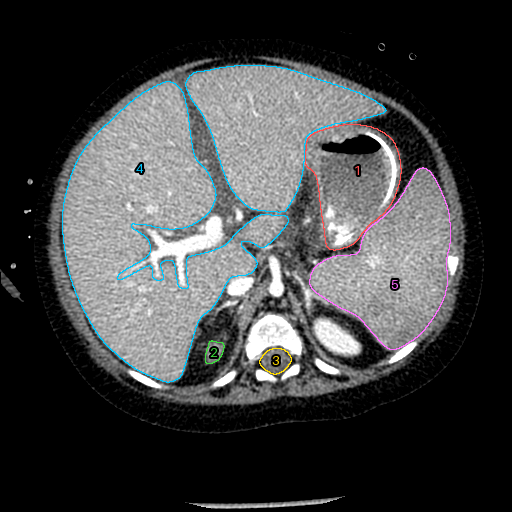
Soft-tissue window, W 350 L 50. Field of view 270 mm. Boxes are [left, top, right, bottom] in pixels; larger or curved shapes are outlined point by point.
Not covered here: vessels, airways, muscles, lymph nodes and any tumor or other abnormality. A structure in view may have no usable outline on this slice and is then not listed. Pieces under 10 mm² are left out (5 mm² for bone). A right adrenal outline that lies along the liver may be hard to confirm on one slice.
Axial CT, male, 2 years old, contrast-enhanced.
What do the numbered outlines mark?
1: stomach
2: right kidney
3: spinal canal
4: liver
5: spleen
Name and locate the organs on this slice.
| Structure | Location |
|---|---|
| Liver | outline 165,81 175,83 183,92 193,152 212,180 215,200 204,217 187,227 168,229 133,223 131,226 148,239 150,252 117,278 150,265 152,276 160,280 163,278 160,263 172,260 177,283 186,288 188,256 224,245 260,214 285,215 288,218 285,227 266,246 241,242 255,258 256,267 251,273 228,280 215,304 197,323 182,374 169,382 135,369 99,337 72,285 62,234 62,210 68,181 85,146 130,101; outline 234,65 265,65 294,70 359,92 386,110 310,133 305,139 299,186 286,210 252,209 230,188 210,130 185,86 193,72 |
| Right adrenal gland | outline 232,300 238,301 234,306 231,315 229,314 229,308 226,307 221,309 212,321 204,324 205,321 213,316 215,310 221,304 226,301 |
| Right kidney | [205, 340, 224, 363] |
| Spinal canal | outline 272,348 284,349 288,352 291,357 291,361 288,366 283,371 276,374 270,373 265,370 259,363 259,360 262,355 267,350 |
| Left adrenal gland | outline 294,270 301,277 304,284 307,287 308,286 317,296 325,300 329,304 326,305 313,297 311,302 311,313 309,315 301,284 292,273 292,271 |
| Stomach | outline 343,124 371,126 388,135 397,148 401,173 395,196 385,212 353,244 333,250 325,243 317,180 305,164 305,150 311,134 |
| Spleen | outline 422,167 435,178 449,213 447,286 438,310 425,329 405,345 389,349 357,316 316,293 309,279 313,268 323,260 336,255 355,254 365,231 394,205 415,171 |
| Left kidney | outline 318,317 330,318 356,338 362,345 361,353 358,356 354,357 339,357 333,355 323,347 314,336 311,329 314,320 |
| Bones | [130, 371, 160, 387]; [214, 372, 235, 385]; outline 267,315 279,316 290,325 300,341 301,351 299,354 293,353 282,345 277,344 268,345 251,359 248,357 246,346 249,342 248,338 252,328 259,320; [256, 370, 274, 380]; [282, 364, 299, 378]; [316, 359, 337, 373]; [390, 342, 415, 362]; [448, 256, 457, 273] |
| Skin surface | outline 229,38 290,40 345,54 375,66 423,103 461,159 473,188 482,229 484,268 479,302 467,336 453,359 432,380 400,399 344,419 284,423 230,433 178,431 137,419 105,400 75,369 54,334 36,278 33,221 40,185 58,146 86,107 135,65 181,44 |